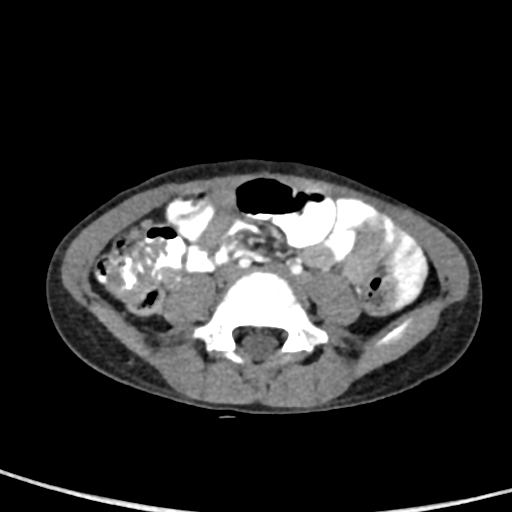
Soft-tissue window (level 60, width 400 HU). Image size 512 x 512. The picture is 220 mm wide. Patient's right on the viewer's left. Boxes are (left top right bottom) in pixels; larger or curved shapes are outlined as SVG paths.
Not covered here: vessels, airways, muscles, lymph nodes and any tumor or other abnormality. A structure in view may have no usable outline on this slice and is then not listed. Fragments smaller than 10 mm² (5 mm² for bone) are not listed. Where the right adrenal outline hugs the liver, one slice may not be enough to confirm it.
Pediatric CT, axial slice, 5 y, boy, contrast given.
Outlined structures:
Small bowel at outline M259 176L291 180L317 188L335 199L354 198L391 218L420 245L425 255L427 275L419 295L393 312L395 280L389 272L376 269L359 286L338 270L307 267L300 252L287 246L284 234L273 226L260 235L245 239L249 248L272 261L255 263L243 256L224 263L213 273H188L185 270L188 243L164 215L171 197L185 189Z. The large bowel is at outline M147 218L155 223L171 225L181 235L187 248L181 274L157 311L139 317L129 312L121 301L106 290L95 277L93 267L97 258L110 249L116 237Z; (363 271 393 316). Bone: outline M254 272L270 273L282 279L308 321L325 332L327 340L315 343L309 351L283 352L281 350L288 338L285 329L238 325L231 335L235 344L233 353L241 359L240 362L226 356L224 351L209 350L206 341L195 336L194 332L212 319L230 288L242 277Z; outline M404 323H406V325L399 335L385 342H381L389 333Z. Body surface (skin) at outline M235 159L298 162L324 168L387 193L452 230L465 243L476 262L482 295L477 328L459 359L441 374L405 393L362 405L295 414L226 412L181 403L119 383L80 359L60 336L47 302L48 269L62 239L100 205L144 180L183 166Z.